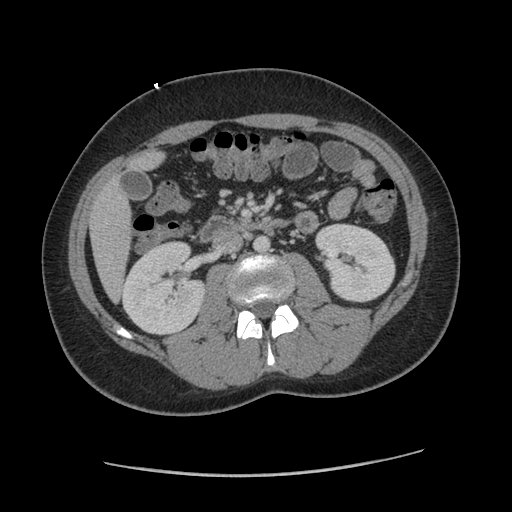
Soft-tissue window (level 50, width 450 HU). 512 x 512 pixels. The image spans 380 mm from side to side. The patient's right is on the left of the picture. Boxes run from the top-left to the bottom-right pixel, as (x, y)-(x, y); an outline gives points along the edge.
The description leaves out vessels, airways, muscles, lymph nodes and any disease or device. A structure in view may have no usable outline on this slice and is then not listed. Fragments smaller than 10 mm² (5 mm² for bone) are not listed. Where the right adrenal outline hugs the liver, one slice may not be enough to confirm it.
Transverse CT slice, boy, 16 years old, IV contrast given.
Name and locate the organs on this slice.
Liver: outline (116, 172) (119, 173) (118, 183) (127, 197) (130, 209) (130, 241) (122, 292) (117, 303) (108, 295) (103, 285) (89, 229) (90, 214) (95, 200); (126, 150)-(164, 170)
Gallbladder: (120, 170)-(151, 197)
Right kidney: outline (175, 242) (187, 246) (185, 263) (190, 277) (202, 282) (201, 300) (197, 313) (185, 326) (168, 333) (155, 333) (137, 324) (126, 311) (123, 301) (125, 282) (130, 270) (142, 257) (159, 246)
Large intestine: (132, 212)-(192, 253); (362, 177)-(396, 223)
Small intestine: (145, 178)-(189, 214); outline (215, 130) (250, 132) (263, 140) (285, 133) (300, 134) (314, 146) (328, 140) (350, 144) (359, 149) (363, 158) (375, 164) (374, 182) (358, 193) (344, 219) (335, 219) (329, 213) (329, 203) (337, 193) (357, 181) (350, 173) (337, 172) (320, 157) (315, 168) (298, 179) (289, 178) (278, 165) (262, 180) (249, 178) (243, 181) (235, 174) (229, 179) (221, 179) (210, 159) (197, 160) (186, 152) (194, 138); (296, 210)-(319, 234)
Duodenum: outline (216, 215) (234, 219) (289, 217) (291, 218) (293, 223) (289, 228) (282, 230) (235, 231) (221, 229) (209, 241) (202, 241) (202, 229) (207, 221)
Left kidney: outline (333, 224) (347, 224) (367, 230) (387, 248) (394, 263) (394, 273) (388, 286) (376, 297) (366, 301) (351, 301) (331, 287) (330, 274) (320, 258) (316, 236) (321, 229)
Bones: (117, 328)-(130, 337); (237, 311)-(261, 339); outline (260, 255) (263, 258) (267, 258) (271, 261) (263, 261) (259, 264) (259, 267) (241, 269) (242, 262) (244, 260) (247, 258) (252, 258); (247, 299)-(251, 301); (254, 293)-(267, 298); (267, 348)-(274, 365); (271, 305)-(298, 337)
Skin surface: outline (246, 68) (294, 70) (338, 84) (377, 108) (426, 153) (447, 187) (459, 232) (459, 280) (451, 318) (437, 345) (419, 364) (400, 377) (361, 393) (339, 397) (272, 393) (205, 415) (161, 415) (122, 405) (97, 391) (80, 376) (56, 335) (42, 278) (42, 242) (48, 216) (66, 177) (86, 145) (123, 106) (172, 80)